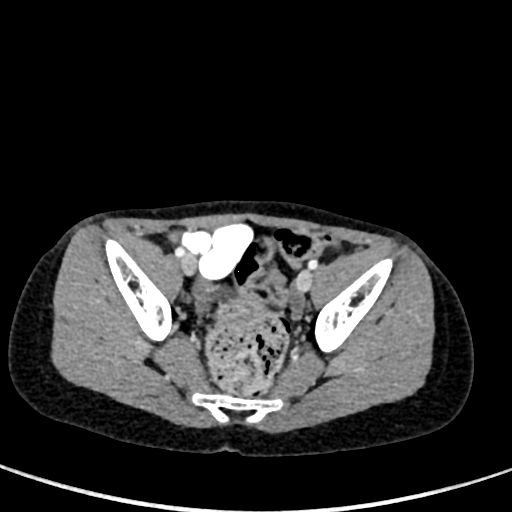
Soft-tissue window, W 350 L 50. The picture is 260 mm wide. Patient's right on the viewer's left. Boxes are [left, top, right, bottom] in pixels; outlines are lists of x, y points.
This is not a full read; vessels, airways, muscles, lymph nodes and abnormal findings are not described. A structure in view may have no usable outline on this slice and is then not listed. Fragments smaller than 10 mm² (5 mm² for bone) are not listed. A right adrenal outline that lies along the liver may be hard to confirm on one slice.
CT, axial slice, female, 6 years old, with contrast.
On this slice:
[{"structure": "small intestine", "location": ["outline 238,223 250,226 253,229 253,235 229,273 221,279 210,279 203,275 195,253 181,245 170,243 166,239 167,232 171,228 199,231"]},
{"structure": "gonads (ovaries)", "location": ["outline 197,275 200,275 207,280 211,280 215,285 229,288 234,291 235,294 226,301 202,301 196,299 192,295 192,286", "[289, 291, 304, 313]"]},
{"structure": "rectum", "location": ["outline 274,313 286,316 291,322 292,331 271,390 262,397 248,398 228,393 216,386 205,359 204,345 208,333 229,320 250,323"]},
{"structure": "large intestine", "location": ["outline 282,227 310,233 329,233 337,237 340,243 328,246 319,257 307,259 296,270 291,269 277,251 275,259 279,269 290,281 294,279 296,282 284,311 271,312 249,322 230,318 214,325 211,318 213,310 229,301 237,292 232,270 252,239"]},
{"structure": "skeleton", "location": ["outline 108,240 113,240 120,245 167,300 171,313 171,327 163,339 155,340 146,334 119,290 106,252", "outline 202,392 211,393 214,395 230,396 233,398 240,398 244,400 252,400 257,397 264,399 274,398 280,400 282,404 278,409 267,412 256,422 248,421 248,418 258,411 255,408 238,409 219,405 217,409 227,418 225,421 220,421 212,414 208,408 200,404 196,404 193,401 192,398 194,394", "outline 385,259 391,261 391,267 375,301 336,348 330,351 321,349 316,339 315,326 322,309 374,265"]},
{"structure": "outer skin contour", "location": ["outline 212,200 305,204 385,226 416,243 452,285 471,333 473,377 465,403 457,415 428,435 388,447 302,459 248,459 227,453 189,455 132,447 54,421 33,409 14,387 8,369 7,347 16,304 40,258 66,231 91,215 110,210"]}]